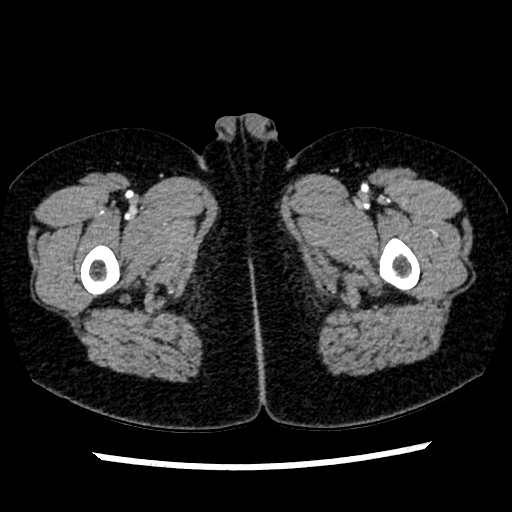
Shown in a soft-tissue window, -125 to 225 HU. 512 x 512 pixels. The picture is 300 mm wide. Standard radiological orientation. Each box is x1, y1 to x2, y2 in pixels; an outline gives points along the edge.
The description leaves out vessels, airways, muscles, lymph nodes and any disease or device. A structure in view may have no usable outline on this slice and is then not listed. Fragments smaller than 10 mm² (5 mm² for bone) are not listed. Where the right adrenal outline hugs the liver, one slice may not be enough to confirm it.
Axial CT, male, 10 years old, IV contrast given.
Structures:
Gonads (testes) at x1=216 y1=116 x2=236 y2=135; x1=244 y1=112 x2=268 y2=137. Bones: x1=80 y1=245 x2=119 y2=294; x1=379 y1=238 x2=419 y2=289. Skin surface: outline [248, 111, 267, 118, 282, 142, 293, 150, 346, 128, 386, 128, 453, 150, 473, 163, 491, 181, 510, 213, 510, 298, 489, 358, 475, 379, 441, 401, 374, 425, 314, 431, 286, 427, 261, 417, 241, 427, 205, 433, 159, 431, 112, 421, 71, 405, 34, 380, 22, 358, 1, 298, 1, 213, 15, 179, 44, 154, 92, 134, 117, 128, 144, 128, 167, 134, 189, 146, 200, 147, 212, 137, 213, 124, 218, 117, 247, 114].